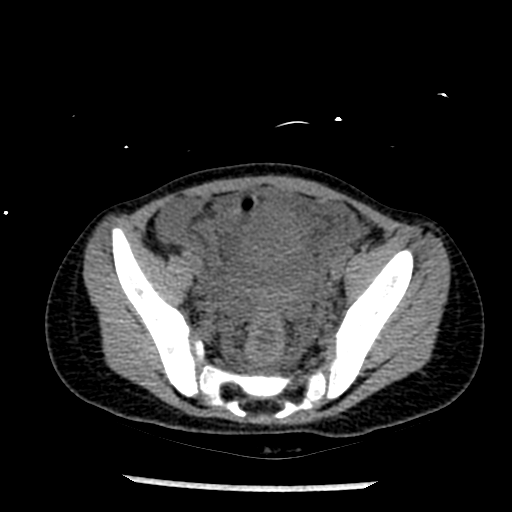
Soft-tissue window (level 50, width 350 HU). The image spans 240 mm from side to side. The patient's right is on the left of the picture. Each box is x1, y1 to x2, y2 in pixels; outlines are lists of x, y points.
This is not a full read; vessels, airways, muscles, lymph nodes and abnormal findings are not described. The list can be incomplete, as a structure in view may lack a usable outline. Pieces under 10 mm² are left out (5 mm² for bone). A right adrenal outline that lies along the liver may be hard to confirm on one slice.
CT, axial slice, female aged 4.
Anatomy:
| Organ or tissue | Where |
|---|---|
| Small intestine | outline [179, 197, 199, 198, 204, 201, 204, 204, 189, 224, 184, 234, 180, 238, 168, 242, 159, 236, 155, 227, 155, 220, 160, 210, 169, 201]; x1=240 y1=193 x2=258 y2=215 |
| Urinary bladder | outline [266, 207, 280, 207, 296, 213, 307, 225, 312, 239, 312, 256, 306, 268, 294, 279, 281, 284, 268, 283, 256, 277, 245, 266, 240, 254, 240, 242, 246, 224, 257, 211] |
| Rectum | outline [264, 311, 274, 312, 280, 317, 285, 333, 285, 346, 283, 353, 278, 360, 270, 363, 252, 361, 246, 354, 246, 343, 250, 323, 257, 313] |
| Large intestine | x1=251 y1=289 x2=276 y2=309 |
| Bones | outline [116, 228, 124, 235, 134, 259, 154, 291, 181, 314, 188, 327, 187, 339, 194, 362, 197, 389, 191, 395, 181, 392, 170, 381, 149, 330, 121, 286, 113, 253, 113, 231]; x1=196 y1=342 x2=202 y2=355; outline [206, 366, 227, 374, 241, 377, 275, 377, 287, 381, 278, 392, 265, 396, 251, 394, 233, 380, 222, 381, 218, 385, 217, 391, 217, 395, 221, 403, 216, 404, 212, 402, 214, 398, 202, 390, 200, 386, 200, 376]; x1=227 y1=402 x2=245 y2=416; outline [318, 374, 321, 374, 323, 376, 325, 384, 324, 392, 317, 399, 310, 401, 311, 406, 307, 408, 300, 407, 286, 416, 277, 417, 276, 415, 286, 407, 287, 403, 298, 407, 308, 398, 307, 393, 309, 390, 311, 378]; outline [401, 251, 409, 252, 412, 259, 408, 285, 367, 351, 351, 383, 335, 397, 328, 397, 331, 368, 337, 358, 336, 334, 346, 313, 390, 260] |
| Skin surface | outline [248, 162, 283, 162, 320, 170, 385, 204, 431, 219, 453, 239, 475, 279, 485, 324, 483, 350, 475, 374, 454, 401, 406, 423, 355, 437, 335, 439, 307, 432, 219, 436, 184, 433, 124, 419, 83, 401, 64, 384, 48, 353, 44, 318, 54, 277, 80, 233, 107, 208, 181, 176, 206, 168] |